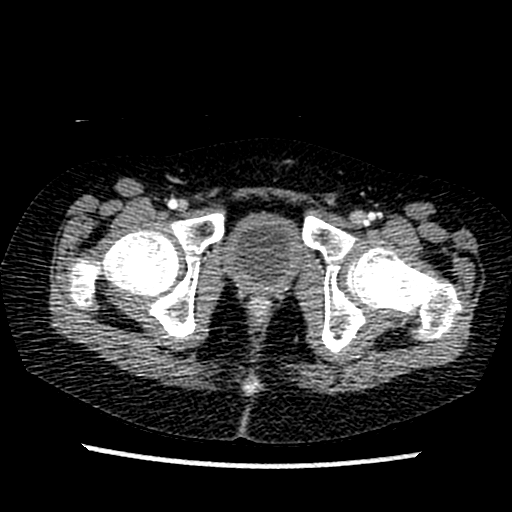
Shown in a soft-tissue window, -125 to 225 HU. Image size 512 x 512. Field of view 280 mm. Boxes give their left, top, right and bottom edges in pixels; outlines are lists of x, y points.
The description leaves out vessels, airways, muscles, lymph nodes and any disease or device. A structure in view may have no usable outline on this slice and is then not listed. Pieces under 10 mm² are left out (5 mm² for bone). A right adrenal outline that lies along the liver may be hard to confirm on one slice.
Axial CT, 10 y, male, with intravenous contrast.
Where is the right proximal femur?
At left=70, top=261, right=98, bottom=306; outline (138, 231) (149, 231) (161, 235) (171, 245) (177, 258) (177, 272) (174, 280) (166, 289) (156, 294) (131, 293) (107, 282) (103, 276) (103, 258) (109, 249) (124, 236).
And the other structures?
- Urinary bladder: outline (257, 212) (285, 218) (297, 231) (301, 245) (301, 262) (295, 278) (286, 288) (270, 294) (256, 294) (238, 288) (228, 275) (224, 262) (224, 244) (228, 235) (241, 220)
- Rectum: left=247, top=297, right=271, bottom=330
- Left proximal femur: outline (371, 249) (387, 250) (407, 266) (451, 284) (460, 308) (451, 325) (438, 338) (422, 340) (419, 337) (421, 318) (416, 308) (403, 311) (391, 307) (367, 306) (354, 297) (348, 284) (349, 271) (355, 260)
- Other bones: outline (214, 213) (219, 213) (223, 217) (223, 233) (217, 241) (209, 243) (204, 248) (199, 260) (192, 309) (194, 329) (188, 334) (190, 336) (177, 337) (169, 334) (149, 311) (153, 303) (174, 290) (188, 270) (186, 252) (171, 225) (177, 220) (192, 220); outline (308, 216) (313, 216) (320, 219) (355, 239) (351, 247) (342, 257) (328, 262) (319, 249) (310, 247) (305, 243) (302, 233) (305, 219); outline (330, 265) (339, 266) (335, 276) (336, 286) (347, 300) (361, 311) (365, 321) (357, 329) (355, 336) (337, 352) (326, 347) (321, 335) (325, 321) (325, 294) (323, 289) (326, 276) (325, 271)
- Skin surface: outline (273, 137) (316, 144) (387, 170) (453, 182) (488, 200) (510, 220) (510, 299) (489, 359) (466, 396) (420, 419) (345, 441) (307, 447) (261, 447) (244, 442) (186, 441) (150, 433) (94, 411) (55, 391) (33, 375) (20, 354) (1, 298) (0, 261) (22, 214) (46, 184) (78, 164) (99, 158) (159, 156) (221, 142)